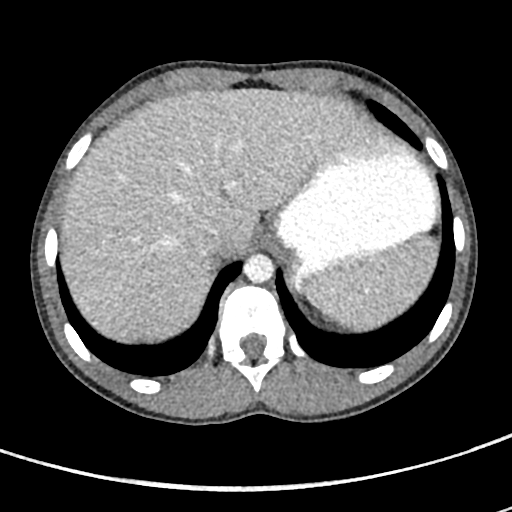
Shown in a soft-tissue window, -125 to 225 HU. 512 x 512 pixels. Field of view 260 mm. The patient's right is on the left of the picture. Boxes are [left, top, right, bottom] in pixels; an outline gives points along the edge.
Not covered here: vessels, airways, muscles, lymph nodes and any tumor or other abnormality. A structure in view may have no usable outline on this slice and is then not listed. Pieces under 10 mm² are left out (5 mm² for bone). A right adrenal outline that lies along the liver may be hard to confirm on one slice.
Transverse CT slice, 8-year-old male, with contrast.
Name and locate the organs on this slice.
Liver: outline 220,90 297,91 331,96 364,112 377,127 378,134 363,143 330,154 280,203 260,212 248,243 239,251 224,253 217,258 209,288 188,326 173,335 148,342 134,343 108,337 84,316 64,272 60,246 63,205 68,187 97,138 122,117 168,96. Right lung: outline 233,264 239,265 239,271 227,282 219,295 215,324 205,345 188,365 171,373 133,373 101,359 82,340 62,302 62,284 73,309 87,328 98,338 114,346 165,346 183,338 196,325 216,279 225,268. Spinal canal at outline 250,335 259,336 263,341 263,350 261,354 256,358 249,357 242,348 243,341. Stomach at outline 379,136 388,136 402,143 428,169 439,200 434,225 429,231 417,233 399,245 309,276 301,282 299,293 292,282 288,257 274,234 272,218 276,210 327,158. Left lung at outline 442,187 451,214 453,270 447,296 429,330 400,355 376,365 345,367 313,357 300,344 286,316 278,292 278,277 296,310 314,330 322,334 351,338 377,334 389,328 424,300 436,275 444,243; outline 372,103 382,106 397,119 400,120 416,138 419,144 416,146 399,133 397,133 391,127 389,127 376,114 376,112 372,108. Spleen: outline 419,235 429,236 437,244 437,258 431,274 417,298 400,314 378,327 361,332 341,327 328,319 302,290 302,284 317,274 381,254. Left kidney: [321, 323, 328, 329]. The skeleton is at [45, 229, 57, 265]; outline 66,324 68,324 75,331 87,350 89,354 88,360 85,360 79,356 70,345 64,331 64,327; outline 87,135 89,135 90,137 87,149 74,166 70,168 67,167 66,162 68,154 74,145 80,139; [131, 379, 159, 393]; outline 245,286 262,288 273,296 284,327 283,354 265,373 257,391 251,382 224,358 220,337 225,301 235,290 with a hole 252,331 266,337 264,355 269,360 266,364 254,368 241,366 238,363 244,357 239,340; [290, 336, 303, 355]; outline 386,365 390,365 393,369 390,374 382,380 373,383 365,383 360,380 360,374; [426, 138, 446, 167]; [430, 304, 451, 341]; [454, 217, 464, 250]. Outer skin contour: outline 318,59 354,64 389,81 427,116 455,158 473,211 477,237 473,294 455,341 425,376 401,393 360,415 325,423 296,423 259,415 225,423 184,425 144,417 103,398 78,380 52,349 40,323 32,291 30,247 34,221 50,175 66,144 105,99 131,78 152,67 183,60 266,63.